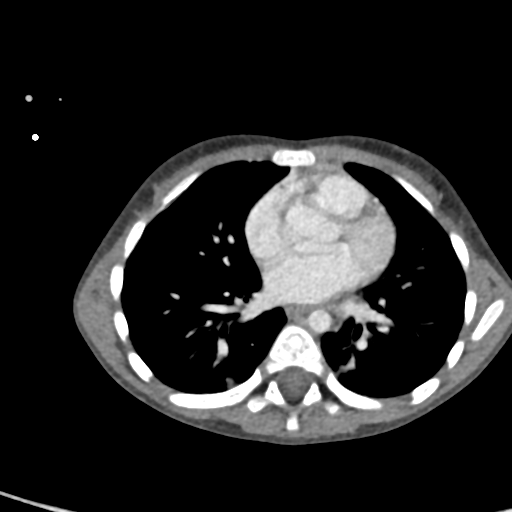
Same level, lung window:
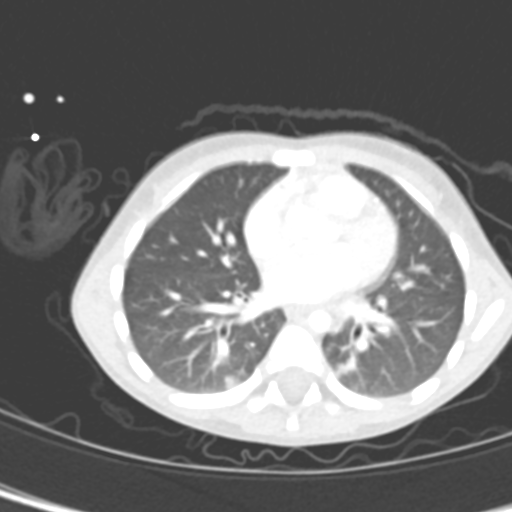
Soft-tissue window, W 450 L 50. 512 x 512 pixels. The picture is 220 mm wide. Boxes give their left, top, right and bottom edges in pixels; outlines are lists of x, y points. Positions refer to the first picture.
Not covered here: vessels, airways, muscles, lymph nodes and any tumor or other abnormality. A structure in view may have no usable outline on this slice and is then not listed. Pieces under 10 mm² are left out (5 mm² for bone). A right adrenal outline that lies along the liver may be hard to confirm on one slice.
Pediatric CT, axial slice, 3-year-old male, with contrast.
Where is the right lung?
Outline (234, 162) (269, 162) (287, 171) (254, 201) (243, 222) (247, 251) (261, 283) (256, 291) (248, 295) (234, 295) (229, 303) (202, 303) (197, 308) (200, 311) (221, 317) (217, 320) (208, 318) (191, 328) (184, 337) (188, 338) (199, 329) (215, 331) (211, 348) (211, 368) (214, 369) (230, 355) (228, 336) (232, 325) (245, 324) (275, 308) (283, 311) (285, 321) (247, 378) (241, 381) (226, 375) (222, 389) (184, 391) (158, 377) (134, 346) (122, 305) (124, 271) (144, 231) (160, 214) (201, 176).
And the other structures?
- Vertebral canal: left=279, top=368, right=309, bottom=399
- Left lung: left=322, top=322, right=352, bottom=367; outline (349, 164) (372, 168) (388, 176) (438, 224) (449, 240) (465, 281) (463, 320) (443, 362) (424, 381) (395, 395) (362, 393) (347, 387) (340, 379) (343, 374) (356, 369) (357, 354) (366, 350) (373, 340) (374, 334) (369, 329) (371, 325) (385, 336) (396, 328) (385, 311) (386, 299) (380, 295) (375, 307) (365, 296) (386, 278) (392, 266) (398, 244) (398, 227) (379, 197) (347, 169)
- Heart: outline (324, 173) (348, 176) (380, 203) (395, 232) (391, 257) (372, 280) (335, 299) (318, 303) (275, 301) (268, 294) (248, 244) (248, 217) (256, 204) (279, 183)
- Esophagus: left=289, top=306, right=311, bottom=319
- Bone: left=110, top=266, right=122, bottom=298; left=114, top=312, right=127, bottom=339; left=124, top=221, right=144, bottom=256; left=128, top=353, right=151, bottom=380; outline (193, 174) (196, 174) (194, 179) (184, 189) (165, 204) (163, 202) (164, 198) (180, 183); outline (257, 369) (259, 370) (261, 376) (261, 380) (259, 383) (241, 400) (231, 405) (213, 408) (190, 408) (177, 405) (170, 399) (170, 396) (173, 394) (201, 395) (225, 392) (247, 381); left=247, top=381, right=284, bottom=412; left=267, top=326, right=322, bottom=374; left=273, top=150, right=314, bottom=166; left=287, top=417, right=297, bottom=429; left=303, top=383, right=320, bottom=405; left=324, top=401, right=337, bottom=414; outline (330, 373) (345, 389) (357, 395) (377, 401) (380, 404) (380, 407) (361, 408) (349, 405) (342, 401) (330, 389) (326, 382) (328, 375); outline (398, 178) (402, 179) (419, 192) (430, 203) (432, 207) (431, 211) (415, 198) (398, 180); left=412, top=378, right=438, bottom=403; left=448, top=341, right=463, bottom=367; left=451, top=233, right=468, bottom=267; left=465, top=291, right=476, bottom=323; left=472, top=300, right=503, bottom=340
- Body surface (skin): outline (236, 134) (283, 138) (368, 136) (405, 147) (434, 165) (457, 191) (496, 256) (510, 270) (510, 342) (472, 381) (430, 411) (388, 431) (341, 441) (292, 445) (222, 435) (170, 417) (127, 391) (101, 365) (78, 328) (74, 297) (80, 278) (123, 207) (159, 165) (188, 146)